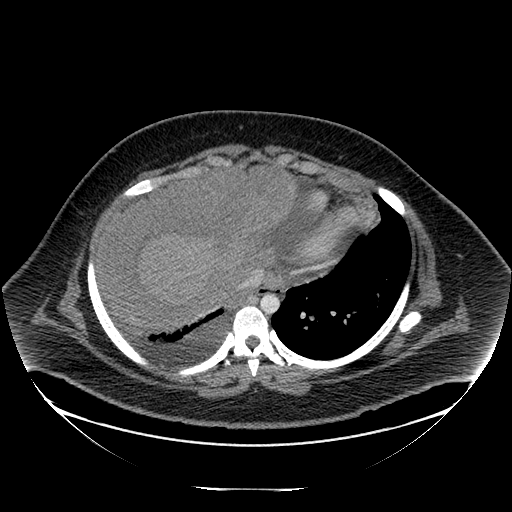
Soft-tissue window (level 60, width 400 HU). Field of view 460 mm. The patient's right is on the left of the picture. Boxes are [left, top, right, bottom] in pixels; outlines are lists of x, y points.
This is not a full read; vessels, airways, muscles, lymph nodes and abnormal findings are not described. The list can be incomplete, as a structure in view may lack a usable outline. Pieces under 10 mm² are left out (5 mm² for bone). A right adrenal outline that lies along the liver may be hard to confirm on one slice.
Axial CT, 15-year-old female, with intravenous contrast.
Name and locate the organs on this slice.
Liver at outline 254,196 269,202 283,216 278,223 250,237 239,260 227,275 207,282 197,295 181,303 160,302 143,288 137,274 137,261 141,249 148,242 166,232 210,237 213,240 214,261 243,222. Spinal canal: [245, 335, 259, 347]. Left lung: outline 377,197 401,216 410,240 410,263 396,302 382,324 345,355 317,359 293,351 281,341 273,327 273,315 290,289 319,280 334,271 354,243 381,223 with a hole 331,309 337,313 334,317 330,315 with a hole 355,309 358,311 351,315 345,326 342,320 with a hole 303,310 313,314 318,321 301,320 300,312. The heart is at outline 312,185 365,198 372,203 374,215 372,221 357,232 345,249 334,258 315,267 290,269 287,267 288,255 303,232 300,222 302,198. The bones are at outline 91,264 93,267 95,277 94,279 96,282 96,287 100,299 110,320 121,336 137,353 144,363 135,361 125,354 110,338 100,323 92,303 88,285 88,271 89,266; outline 145,180 150,181 150,185 152,188 149,191 127,195 126,192 130,188; outline 407,286 408,292 402,311 388,333 368,352 347,363 329,368 309,368 291,363 283,368 276,366 274,361 261,352 255,357 258,360 255,375 248,365 248,361 254,358 243,354 235,354 231,359 227,359 224,369 214,365 192,374 181,373 210,358 228,334 234,334 233,326 237,313 245,307 253,306 265,318 268,332 273,330 278,339 295,354 314,361 338,360 357,350 377,333 390,317 with a hole 251,334 260,339 260,343 251,352 244,341; outline 380,188 391,192 401,201 404,207 403,213 397,211 380,195; [400, 312, 420, 331]. Skin surface: outline 207,110 300,114 354,128 393,151 477,225 511,268 511,287 494,349 473,383 435,387 381,409 334,423 288,429 211,429 125,411 26,367 9,323 2,296 4,284 36,247 76,185 107,151 149,124.